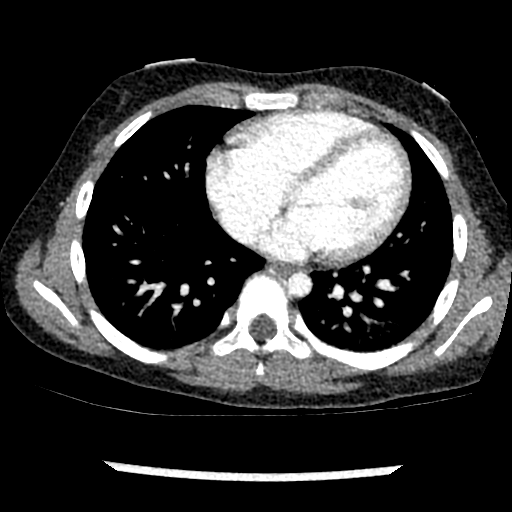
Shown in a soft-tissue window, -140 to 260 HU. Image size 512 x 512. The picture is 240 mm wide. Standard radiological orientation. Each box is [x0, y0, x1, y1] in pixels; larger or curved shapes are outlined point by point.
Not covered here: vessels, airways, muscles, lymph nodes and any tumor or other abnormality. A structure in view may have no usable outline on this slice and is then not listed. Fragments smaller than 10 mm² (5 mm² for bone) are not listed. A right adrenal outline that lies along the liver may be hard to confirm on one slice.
Axial CT, 7 y, girl, IV contrast given.
Structures:
The right lung is at outline 189,105 251,113 232,126 207,155 204,186 214,220 229,237 264,262 260,269 244,279 236,299 211,332 188,343 153,347 123,333 97,305 87,278 83,231 96,183 118,149 148,121 with a hole 143,281 163,282 165,287 157,296 152,290 139,294 137,289. The heart is at outline 290,109 330,110 369,120 386,129 400,143 409,161 410,192 403,214 377,247 339,267 316,269 267,259 231,236 210,207 206,173 210,153 217,143 232,128 249,118. Spinal canal: [252, 317, 275, 339]. Esophagus: [269, 261, 295, 277]. Left lung at outline 317,286 319,286 322,289 322,293 320,296 323,299 323,301 317,302 315,304 315,311 318,313 321,312 321,308 326,305 329,306 330,309 329,316 325,315 321,317 315,322 316,327 314,329 311,329 304,318 304,314 300,308 300,303 307,298; outline 399,131 421,149 435,169 451,217 451,256 447,273 429,310 417,314 389,311 387,301 380,294 369,294 357,286 346,286 341,282 342,279 354,279 362,286 390,295 399,294 413,282 412,270 408,267 383,276 374,277 372,274 375,254 396,244 399,248 406,246 411,239 409,235 404,237 399,228 410,206 414,182 410,155 396,133. Nipple region of the left breast at [424, 109, 437, 131]. Skeleton at outline 35,281 38,281 50,289 59,298 75,318 77,322 76,325 72,325 55,305 45,299 38,292 33,285; [70, 240, 84, 282]; [75, 181, 93, 218]; outline 91,310 98,313 120,333 140,347 150,352 162,354 166,357 165,359 162,361 149,363 136,359 125,353 107,340 100,332 92,319 90,312; outline 147,112 149,112 150,115 146,121 123,142 117,146 115,145 114,143 119,133 136,118; outline 256,276 268,277 283,289 287,300 288,329 310,349 307,357 296,357 284,349 272,351 263,349 267,341 277,333 275,320 264,312 254,317 248,325 248,333 258,347 257,349 250,351 242,347 236,348 223,355 214,352 213,346 235,328 238,322 236,314 240,296 247,283; [222, 313, 229, 324]; [245, 93, 297, 109]; [256, 364, 263, 374]; outline 298,314 307,329 321,343 335,350 353,352 355,354 376,354 379,352 385,352 390,348 402,344 411,343 412,345 410,350 405,355 386,366 375,369 357,368 317,351 308,339 294,327 295,319; outline 413,131 425,138 437,150 448,170 447,177 444,177 434,165 412,134; outline 453,280 457,280 458,284 452,304 443,318 435,324 433,314 438,297 446,285; outline 487,296 489,296 492,300 491,305 485,311 476,314 470,318 444,351 439,355 436,355 435,351 450,337 470,310 482,298; [453, 214, 468, 261]. Outer skin contour at outline 172,59 202,60 262,72 367,66 407,76 444,97 469,133 510,211 510,304 487,362 472,382 450,391 363,407 236,408 142,387 75,365 41,349 16,327 1,301 1,239 96,98 121,76 155,62.